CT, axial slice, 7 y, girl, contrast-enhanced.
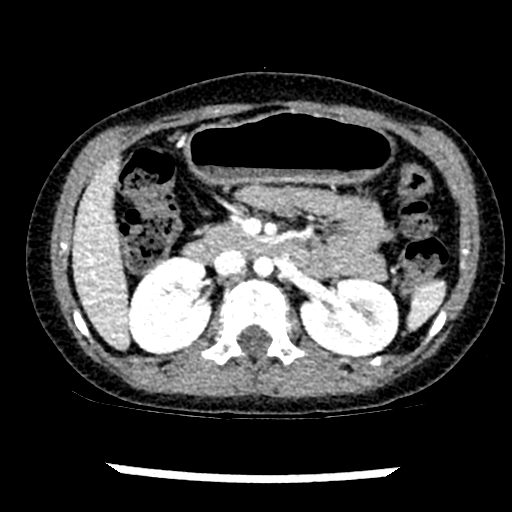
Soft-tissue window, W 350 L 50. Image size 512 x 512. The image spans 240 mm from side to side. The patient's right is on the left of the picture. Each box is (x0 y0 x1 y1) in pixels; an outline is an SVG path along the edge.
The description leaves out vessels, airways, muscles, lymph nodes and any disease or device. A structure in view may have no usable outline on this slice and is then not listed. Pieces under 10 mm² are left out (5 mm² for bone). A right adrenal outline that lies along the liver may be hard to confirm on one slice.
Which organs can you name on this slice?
Liver, large intestine, right kidney, duodenum, stomach, pancreas, small intestine, spinal canal, left kidney and spleen.
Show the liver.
Outline M112 158H117L112 212L127 292L129 347L125 351L112 347L91 323L80 301L72 267L78 204L94 174Z.
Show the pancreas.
Outline M224 221H231L238 224L247 235L254 240L264 244L266 246L265 251L253 259H248L234 247L224 250H218L211 247L206 242L203 235L210 228Z.
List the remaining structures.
- Large intestine: outline M145 144L170 150L176 157L173 196L184 226L168 256L136 276L124 268L122 261L117 226L129 203L118 192L116 181L123 159Z; outline M408 161L423 166L431 175L435 190L425 196L431 206L429 214L433 222L432 231L449 250L450 259L436 274V281L419 285L409 296L403 297L396 286V263L407 241L398 230L400 221L397 210L400 199L396 191L400 182V167Z
- Right kidney: outline M177 256L191 258L204 266L206 274L199 282L198 294L209 302L211 313L196 339L178 350L160 354L145 349L132 336L130 303L142 278L154 267Z
- Duodenum: (181 241 218 264); outline M281 242H292L304 248L310 255L308 262L300 267L292 260V256L289 253L276 256H270L266 254L268 248L271 245Z
- Stomach: outline M281 109L316 112L377 128L393 140L395 155L387 167L361 183L209 184L188 167L184 146L194 130L214 123L240 122Z
- Small intestine: outline M252 185L313 186L336 194H355L377 200L384 226L393 232V239L383 243L379 249L385 258L387 279L375 281L340 276L319 280L307 274L304 269L312 256L302 241L333 235L336 222L310 211L281 217L234 197L236 189Z
- Spinal canal: (242 328 268 353)
- Left kidney: outline M348 279L384 286L397 304L398 327L395 336L384 348L370 355L347 356L322 347L308 334L300 317L299 308L304 300Z
- Spleen: outline M438 282H445L446 284L445 293L440 305L418 327L411 331L407 330L404 327V322L406 316L411 309L410 303L414 292L419 287Z
- Skeleton: (75 315 85 331); outline M251 280L271 284L284 300L287 335L301 352L289 362L270 354L268 350L271 336L263 327L255 323L246 326L237 335L236 340L240 350L238 354L221 363L204 356V352L216 343L222 332V309L226 296L239 284Z; (432 315 444 331)
- Outer skin contour: outline M258 71L338 78L417 106L452 127L483 166L497 199L506 238L507 256L501 286L491 314L475 341L449 371L423 390L382 406L344 413L230 415L157 409L118 399L95 387L68 363L43 328L28 288L26 240L40 190L70 144L100 120L144 100L203 80Z